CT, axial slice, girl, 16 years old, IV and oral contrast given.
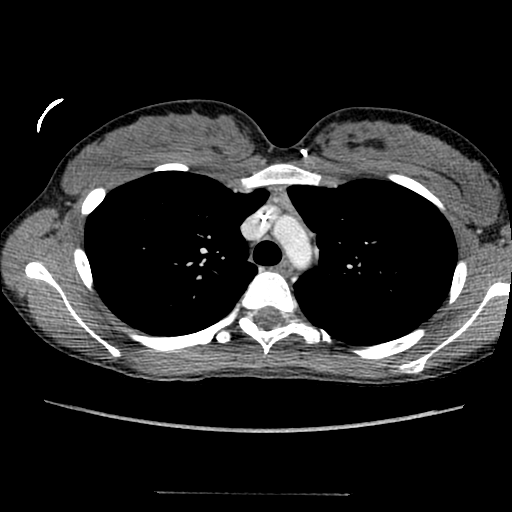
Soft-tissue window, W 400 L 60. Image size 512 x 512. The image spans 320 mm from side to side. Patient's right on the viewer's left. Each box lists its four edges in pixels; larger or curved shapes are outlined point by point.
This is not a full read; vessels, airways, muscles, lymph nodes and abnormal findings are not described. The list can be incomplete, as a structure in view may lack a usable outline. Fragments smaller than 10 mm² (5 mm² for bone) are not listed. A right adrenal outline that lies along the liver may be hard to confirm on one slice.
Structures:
Right breast: outline (180, 100) (214, 101) (237, 108) (260, 130) (262, 148) (238, 161) (182, 150) (145, 151) (108, 163) (76, 195) (68, 195) (59, 188) (56, 180) (60, 164) (87, 136) (130, 112)
Right lung: outline (156, 172) (196, 174) (214, 180) (234, 194) (263, 190) (267, 195) (237, 226) (247, 247) (245, 260) (256, 270) (243, 292) (233, 306) (210, 325) (177, 335) (149, 333) (120, 318) (98, 292) (86, 252) (88, 217) (113, 190) with a hole (197, 231) (204, 235) (209, 233) (212, 238) (200, 238) (195, 234) with a hole (203, 245) (210, 254) (204, 256) (199, 253) (198, 249) with a hole (203, 256) (208, 261) (201, 268) (197, 262)
Spinal canal: outline (265, 307) (275, 308) (278, 310) (280, 314) (280, 321) (273, 327) (262, 327) (256, 321) (256, 315) (258, 311)
Esophagus: left=278, top=261, right=292, bottom=275
Left lung: outline (357, 180) (388, 182) (424, 198) (445, 219) (455, 243) (451, 282) (433, 312) (398, 337) (358, 345) (343, 341) (315, 325) (300, 306) (295, 284) (307, 272) (320, 266) (320, 248) (318, 233) (307, 225) (288, 194) (292, 186) (337, 190)
Left breast: outline (357, 107) (378, 107) (414, 114) (436, 122) (469, 141) (487, 158) (499, 176) (505, 195) (501, 221) (490, 228) (475, 225) (466, 213) (457, 186) (427, 167) (385, 160) (339, 161) (311, 150) (308, 135) (319, 121) (340, 110)
Bones: outline (30, 262) (38, 262) (47, 270) (63, 292) (69, 305) (77, 316) (100, 339) (115, 348) (119, 352) (119, 355) (113, 355) (101, 342) (79, 324) (67, 308) (61, 294) (52, 285) (44, 280) (30, 278) (26, 275) (25, 267); outline (77, 249) (81, 250) (84, 253) (89, 264) (91, 273) (91, 283) (89, 287) (83, 282) (75, 266) (74, 252); outline (97, 188) (101, 188) (104, 191) (104, 196) (102, 200) (90, 212) (82, 213) (81, 206) (84, 200) (91, 191); outline (236, 309) (233, 319) (227, 325) (215, 332) (211, 339) (204, 344) (198, 343) (176, 350) (162, 351) (149, 347) (132, 336) (137, 335) (149, 338) (163, 338) (193, 334) (204, 330) (227, 318); left=155, top=163, right=187, bottom=170; left=216, top=331, right=229, bottom=342; outline (250, 314) (251, 315) (249, 318) (251, 321) (259, 330) (264, 331) (270, 331) (277, 327) (286, 326) (290, 324) (291, 321) (299, 319) (319, 333) (319, 340) (309, 343) (302, 335) (295, 332) (291, 332) (286, 336) (275, 341) (270, 346) (267, 353) (264, 353) (262, 345) (256, 339) (246, 333) (240, 326) (239, 321) (243, 317) (247, 317); outline (277, 164) (288, 164) (306, 172) (315, 174) (320, 178) (316, 184) (274, 183) (246, 187) (242, 183) (243, 179) (249, 178) (261, 170); outline (261, 271) (272, 272) (281, 277) (282, 280) (287, 284) (289, 294) (294, 302) (294, 307) (290, 312) (283, 313) (280, 309) (272, 305) (266, 305) (257, 309) (253, 309) (248, 308) (242, 304) (242, 301) (250, 285); left=321, top=330, right=329, bottom=341; outline (417, 330) (422, 330) (423, 334) (414, 344) (400, 352) (389, 356) (382, 358) (365, 358) (355, 351) (365, 350) (373, 346) (396, 340); outline (394, 174) (405, 176) (422, 185) (439, 200) (442, 207) (440, 207) (416, 191) (392, 180) (389, 177); outline (497, 282) (507, 283) (509, 285) (509, 291) (506, 295) (498, 295) (490, 298) (482, 307) (472, 322) (458, 336) (434, 351) (427, 358) (423, 367) (418, 373) (410, 373) (405, 368) (400, 368) (400, 366) (403, 364) (412, 362) (429, 354) (450, 336) (453, 335) (472, 316) (480, 306) (489, 288); outline (462, 262) (465, 264) (466, 267) (466, 276) (464, 284) (457, 297) (452, 302) (450, 302) (450, 292) (454, 272) (457, 266)
Skin surface: outline (183, 99) (208, 99) (229, 104) (246, 114) (272, 142) (281, 146) (299, 140) (328, 114) (355, 106) (412, 112) (440, 122) (465, 137) (500, 176) (510, 214) (510, 299) (488, 356) (445, 377) (384, 387) (259, 377) (155, 383) (98, 369) (59, 351) (41, 338) (1, 292) (1, 230) (41, 193) (62, 159) (91, 132) (132, 110)